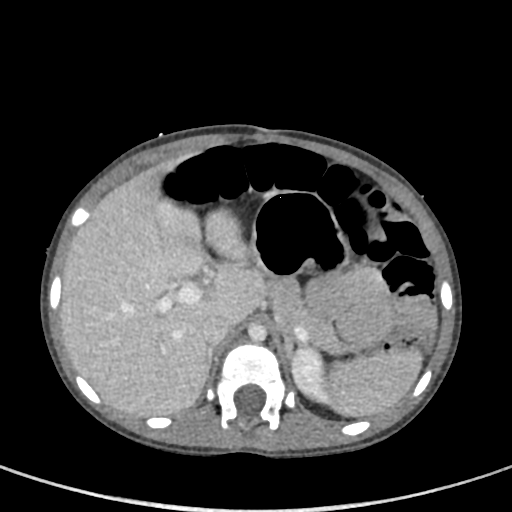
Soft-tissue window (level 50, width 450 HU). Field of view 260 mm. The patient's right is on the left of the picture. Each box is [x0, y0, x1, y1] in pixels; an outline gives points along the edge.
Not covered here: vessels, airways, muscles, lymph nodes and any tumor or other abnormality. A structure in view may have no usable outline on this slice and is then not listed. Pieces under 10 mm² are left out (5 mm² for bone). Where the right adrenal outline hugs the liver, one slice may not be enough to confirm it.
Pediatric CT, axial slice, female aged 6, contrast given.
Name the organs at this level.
Liver, large intestine, duodenum, right adrenal gland, spinal canal, stomach, pancreas, left adrenal gland, left kidney, small intestine and spleen.
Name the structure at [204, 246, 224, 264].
Duodenum.
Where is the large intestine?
Outline 270,140 305,146 331,160 356,168 370,184 390,196 415,221 430,256 418,258 400,254 380,264 365,263 346,243 328,203 308,190 256,191 202,206 178,203 162,191 163,176 200,150 221,144; [382, 325, 435, 353].
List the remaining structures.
Liver: outline 175,158 180,159 159,178 161,194 168,201 195,212 201,227 208,212 230,208 239,219 247,256 261,273 264,297 240,322 228,329 222,340 206,346 204,384 192,404 165,414 133,413 106,403 70,360 61,313 64,265 75,237 109,193 141,172 with a hole 204,243 217,248 226,261 210,265 201,251
Right adrenal gland: [207, 347, 212, 373]
Spinal canal: [234, 384, 265, 413]
Stomach: outline 288,191 311,193 331,212 347,253 345,264 334,273 321,274 307,267 290,276 275,277 252,259 249,243 258,208 269,196
Pancreas: outline 282,279 294,279 297,281 307,311 314,316 327,320 332,325 344,347 343,352 338,354 329,353 316,345 300,325 288,327 283,322 267,297 264,283 266,281
Left adrenal gland: [281, 333, 301, 362]
Left kidney: [292, 346, 328, 403]
Small intestine: outline 400,256 432,265 436,285 436,328 399,323 376,345 353,348 345,343 332,319 312,313 308,308 305,287 310,281 361,266 382,266
Spleen: outline 412,348 421,353 421,365 413,383 400,400 386,409 361,416 348,416 332,409 327,381 327,371 332,363 362,359 389,350
Skeleton: [50, 278, 60, 306]; [72, 209, 88, 224]; [77, 378, 98, 402]; [148, 418, 169, 427]; [206, 389, 214, 397]; outline 244,345 260,346 272,353 277,361 284,393 293,395 292,405 285,401 281,403 278,410 278,424 275,428 272,428 261,415 266,402 266,393 259,385 252,382 245,383 236,389 233,394 235,415 224,426 222,424 222,406 218,396 218,386 223,377 224,363 232,350; [343, 422, 367, 435]; [415, 373, 430, 394]; [441, 284, 451, 307]
Outer skin contour: outline 231,124 312,134 367,152 413,186 447,236 461,292 461,325 455,353 444,378 426,405 405,426 383,441 344,453 290,458 247,453 202,456 163,451 131,441 97,420 71,394 52,361 40,312 42,272 54,231 73,198 104,167 138,144 180,130